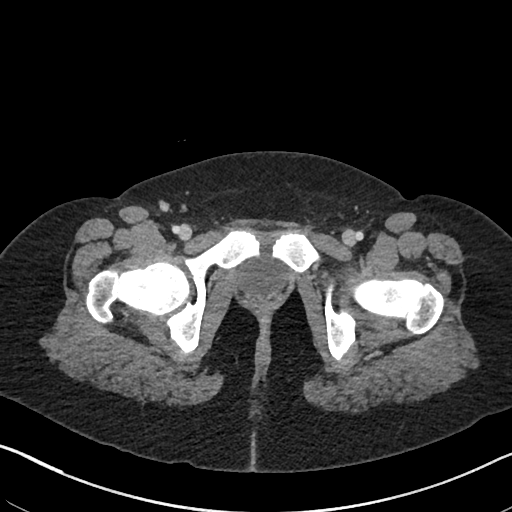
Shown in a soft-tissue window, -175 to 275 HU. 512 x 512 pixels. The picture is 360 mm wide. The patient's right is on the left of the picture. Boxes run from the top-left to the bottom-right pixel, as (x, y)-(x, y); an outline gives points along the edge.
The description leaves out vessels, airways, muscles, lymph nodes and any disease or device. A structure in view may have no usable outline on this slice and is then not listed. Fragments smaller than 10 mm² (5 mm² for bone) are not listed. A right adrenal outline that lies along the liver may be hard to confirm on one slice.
Axial CT image, 9-year-old female, contrast given.
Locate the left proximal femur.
Outline (366, 280) (413, 280) (430, 284) (439, 291) (443, 298) (439, 318) (427, 331) (417, 335) (407, 329) (404, 316) (381, 315) (365, 310) (352, 298) (351, 294) (356, 285).
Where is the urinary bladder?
Outline (255, 256) (270, 256) (276, 258) (283, 262) (287, 268) (287, 281) (285, 286) (281, 291) (269, 298) (254, 297) (244, 292) (238, 283) (237, 272) (239, 266) (246, 259).
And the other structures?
- Right proximal femur: outline (158, 262) (173, 264) (185, 274) (189, 293) (183, 304) (168, 313) (155, 314) (117, 298) (108, 306) (113, 321) (101, 323) (93, 318) (86, 306) (86, 297) (88, 283) (95, 275) (106, 269) (119, 273) (143, 269) (149, 264)
- Rectum: outline (251, 300) (273, 301) (273, 309) (270, 318) (267, 322) (263, 323) (259, 319) (257, 314) (251, 307)
- Other bones: outline (232, 231) (245, 231) (252, 234) (259, 243) (258, 254) (246, 257) (230, 268) (222, 267) (216, 263) (207, 267) (203, 276) (205, 305) (200, 322) (198, 344) (186, 353) (171, 337) (170, 327) (167, 323) (189, 302) (193, 305) (197, 299) (197, 288) (193, 275) (185, 261) (201, 255); outline (288, 233) (302, 234) (317, 253) (317, 259) (313, 261) (303, 271) (296, 271) (282, 259) (275, 257) (272, 254) (276, 240) (279, 239) (282, 235); outline (330, 288) (330, 303) (333, 311) (337, 314) (343, 311) (347, 313) (351, 316) (355, 323) (355, 338) (338, 360) (331, 354) (327, 340) (325, 305) (328, 291)
- Skin surface: outline (266, 150) (331, 158) (378, 178) (405, 196) (435, 195) (457, 200) (483, 213) (510, 234) (510, 411) (489, 415) (461, 433) (428, 447) (374, 463) (315, 473) (244, 475) (204, 471) (181, 463) (147, 461) (84, 439) (0, 396) (1, 249) (36, 218) (66, 202) (116, 196) (144, 180) (202, 160)